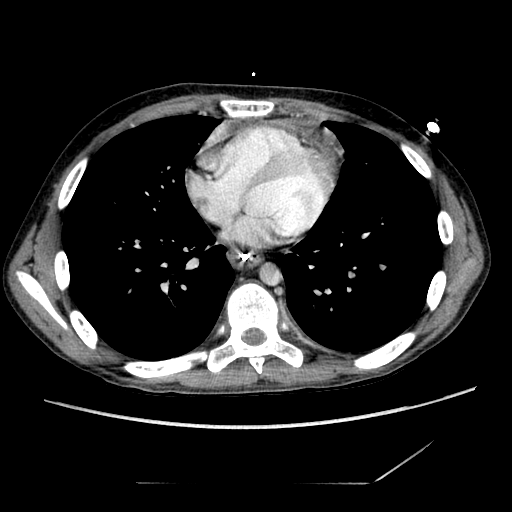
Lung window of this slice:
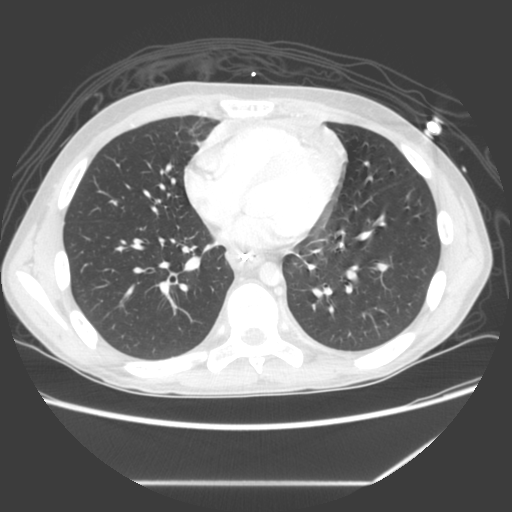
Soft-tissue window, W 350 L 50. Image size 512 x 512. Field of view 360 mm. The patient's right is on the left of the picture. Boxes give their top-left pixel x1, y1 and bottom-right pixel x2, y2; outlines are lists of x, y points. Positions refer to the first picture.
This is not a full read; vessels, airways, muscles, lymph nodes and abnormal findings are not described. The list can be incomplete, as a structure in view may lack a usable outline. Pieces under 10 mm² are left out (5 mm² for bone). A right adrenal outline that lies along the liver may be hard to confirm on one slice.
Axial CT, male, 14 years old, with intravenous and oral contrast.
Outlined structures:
[{"structure": "spinal canal", "location": ["x1=243 y1=328 x2=264 y2=344"]},
{"structure": "right lung", "location": ["outline [190, 114, 212, 118, 217, 124, 202, 141, 196, 142, 198, 149, 183, 169, 185, 193, 213, 238, 203, 250, 222, 246, 233, 271, 233, 280, 215, 322, 201, 342, 184, 353, 164, 359, 141, 359, 113, 347, 74, 300, 70, 289, 70, 264, 62, 240, 64, 215, 87, 167, 104, 145, 119, 134, 143, 124] with a hole [136, 237, 142, 240, 140, 250, 131, 246] with a hole [185, 245, 195, 247, 183, 252, 181, 249] with a hole [192, 255, 200, 258, 200, 265, 195, 270, 185, 270, 183, 266] with a hole [168, 277, 171, 281, 170, 297, 176, 305, 174, 309, 158, 286] with a hole [181, 283, 188, 287, 185, 291, 179, 288]"]},
{"structure": "left lung", "location": ["outline [328, 122, 360, 126, 392, 142, 427, 183, 437, 211, 435, 223, 441, 252, 419, 312, 394, 337, 359, 351, 329, 347, 313, 339, 300, 326, 288, 306, 286, 280, 282, 272, 281, 260, 287, 254, 301, 257, 295, 246, 316, 225, 332, 199, 344, 169, 346, 150] with a hole [381, 215, 384, 217, 383, 226, 377, 221] with a hole [370, 230, 372, 232, 364, 240, 358, 237, 363, 231] with a hole [305, 261, 312, 263, 315, 267, 309, 270] with a hole [379, 263, 388, 267, 382, 272, 377, 268] with a hole [353, 265, 358, 269, 356, 278, 351, 280, 345, 272] with a hole [314, 287, 330, 287, 332, 292, 319, 298, 311, 291]"]},
{"structure": "heart", "location": ["outline [252, 125, 285, 132, 314, 150, 327, 162, 333, 179, 327, 201, 313, 224, 297, 237, 280, 238, 275, 245, 264, 248, 223, 238, 220, 226, 199, 213, 188, 193, 188, 177, 196, 160, 207, 150, 220, 146]"]},
{"structure": "thymus", "location": ["outline [258, 118, 263, 120, 296, 118, 316, 124, 327, 130, 343, 147, 337, 175, 334, 175, 328, 160, 321, 152, 286, 129, 260, 122, 246, 123, 223, 139, 201, 149, 211, 133, 223, 121, 227, 119]"]},
{"structure": "esophagus", "location": ["x1=227 y1=247 x2=263 y2=271"]},
{"structure": "bones", "location": ["outline [18, 272, 22, 272, 29, 275, 39, 284, 55, 312, 65, 323, 65, 328, 27, 291, 19, 279]", "x1=54 y1=252 x2=69 y2=289", "outline [81, 155, 87, 158, 86, 165, 70, 199, 64, 206, 60, 207, 58, 205, 58, 199, 64, 183, 66, 171]", "outline [74, 311, 79, 312, 95, 331, 96, 341, 95, 346, 93, 348, 88, 346, 74, 329, 70, 318, 71, 313]", "outline [246, 284, 255, 285, 273, 299, 277, 308, 276, 329, 279, 337, 301, 352, 301, 364, 298, 367, 276, 355, 266, 354, 261, 356, 263, 362, 260, 373, 246, 356, 237, 357, 218, 372, 212, 372, 208, 368, 207, 357, 185, 370, 165, 376, 146, 378, 126, 369, 128, 364, 134, 362, 159, 362, 201, 352, 208, 356, 230, 337, 232, 328, 228, 317, 228, 302, 232, 294] with a hole [249, 327, 258, 327, 267, 339, 255, 346, 243, 342, 240, 336]", "x1=221 y1=99 x2=273 y2=118", "outline [408, 333, 411, 333, 414, 336, 410, 344, 402, 352, 387, 363, 374, 368, 360, 368, 355, 364, 358, 359, 383, 347, 396, 338]", "outline [403, 146, 413, 150, 425, 162, 430, 172, 429, 176, 423, 175, 410, 162, 402, 149]", "x1=427 y1=272 x2=445 y2=309", "x1=438 y1=212 x2=453 y2=243"]},
{"structure": "skin surface", "location": ["outline [185, 82, 334, 90, 370, 100, 416, 128, 431, 130, 434, 143, 469, 187, 489, 244, 489, 271, 457, 326, 437, 345, 390, 375, 334, 389, 300, 389, 270, 395, 194, 397, 145, 393, 110, 385, 69, 365, 50, 351, 21, 320, 1, 288, 1, 264, 20, 225, 59, 155, 90, 120, 124, 98]"]}]